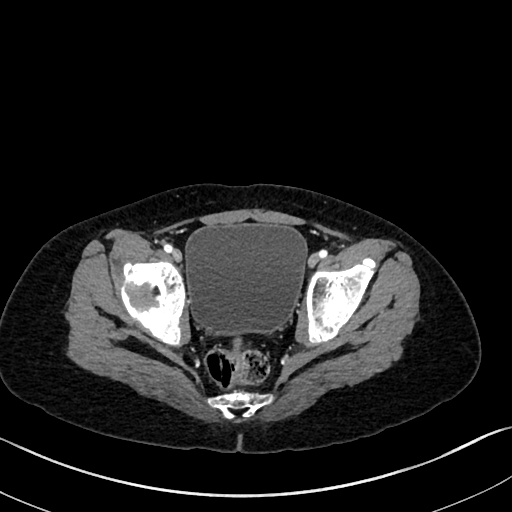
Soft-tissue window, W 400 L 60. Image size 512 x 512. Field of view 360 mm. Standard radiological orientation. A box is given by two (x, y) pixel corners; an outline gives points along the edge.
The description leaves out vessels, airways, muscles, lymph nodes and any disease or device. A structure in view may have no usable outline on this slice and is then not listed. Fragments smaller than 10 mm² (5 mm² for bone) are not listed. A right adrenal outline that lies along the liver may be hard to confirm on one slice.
Axial CT, 13-year-old boy, with contrast.
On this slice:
Bladder at outline (239, 224) (288, 226) (305, 241) (306, 257) (299, 292) (289, 319) (276, 330) (221, 333) (203, 328) (192, 312) (186, 271) (188, 238) (201, 228). Rectum at outline (239, 336) (243, 338) (242, 344) (245, 347) (259, 350) (267, 357) (270, 368) (269, 374) (260, 385) (237, 384) (229, 391) (223, 391) (207, 373) (203, 362) (204, 356) (213, 348) (229, 350) (232, 340). The bone is at outline (157, 262) (171, 264) (180, 276) (183, 285) (184, 298) (177, 324) (179, 328) (177, 343) (168, 343) (155, 336) (129, 313) (122, 299) (123, 287) (130, 305) (138, 311) (146, 311) (159, 306) (156, 298) (160, 294) (160, 290) (156, 285) (151, 286) (147, 281) (140, 285) (132, 281) (127, 282) (124, 275) (124, 266) (127, 263) (133, 265); outline (245, 392) (257, 393) (261, 395) (267, 394) (271, 399) (270, 403) (267, 405) (261, 405) (253, 412) (250, 412) (247, 416) (244, 414) (250, 409) (249, 406) (236, 409) (229, 406) (226, 409) (232, 415) (232, 417) (229, 418) (225, 416) (221, 409) (218, 407) (211, 407) (206, 401) (209, 398) (216, 398) (223, 394) (242, 394); outline (366, 258) (371, 259) (375, 265) (371, 269) (373, 273) (356, 308) (333, 337) (325, 341) (311, 341) (308, 332) (306, 298) (312, 277) (320, 271) (349, 269) (361, 264). The body surface (skin) is at outline (202, 183) (228, 186) (278, 184) (302, 188) (357, 206) (405, 231) (445, 268) (471, 310) (481, 350) (479, 365) (471, 381) (454, 397) (430, 411) (375, 435) (317, 449) (276, 453) (171, 449) (104, 437) (63, 423) (17, 398) (0, 379) (0, 315) (35, 254) (55, 235) (83, 220) (159, 192).